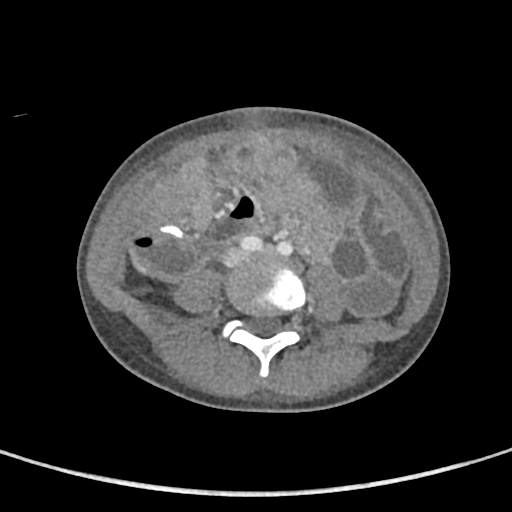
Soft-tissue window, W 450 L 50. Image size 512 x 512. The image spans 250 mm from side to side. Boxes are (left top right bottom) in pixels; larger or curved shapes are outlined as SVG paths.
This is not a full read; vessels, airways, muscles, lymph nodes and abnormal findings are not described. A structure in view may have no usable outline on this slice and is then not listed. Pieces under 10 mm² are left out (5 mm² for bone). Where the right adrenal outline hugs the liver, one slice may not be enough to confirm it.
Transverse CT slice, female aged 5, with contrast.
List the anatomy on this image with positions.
The small bowel is at outline M249 139H271L309 148L342 162L363 177L387 203L405 235L410 252V269L405 280L375 268H368L351 278L338 279L327 267L307 264L291 239V233L303 219L297 209L286 211L281 226L270 234L244 235L208 257L202 256L194 245L202 235L196 218L190 213L179 220L181 237L154 225L135 227V207L160 176L191 158Z with a hole M241 184L254 193L260 209L255 208L248 196H243L224 218H212L217 188Z. The large bowel is at outline M147 227L157 228L162 233L191 245L201 258L200 269L175 284L139 271L130 258L128 246L137 231Z; (338 270 400 318). Bone at (223 320 241 336); outline M237 329L245 330L261 339L271 338L284 331H294L298 335L299 339L296 342L286 345L278 350L268 362L267 375L262 376L260 374L261 361L258 356L243 344L232 341L230 339V336Z; (264 269 305 309). Body surface (skin): outline M251 106L321 112L343 118L374 133L395 149L416 172L431 196L445 232L450 263L449 287L443 313L431 339L417 359L397 378L343 405L302 412H254L220 409L184 399L143 380L114 359L94 333L82 304L77 279L80 241L98 197L121 163L148 139L172 126L208 114Z.